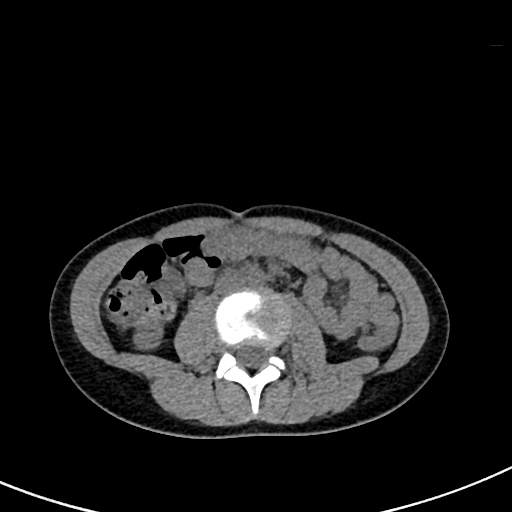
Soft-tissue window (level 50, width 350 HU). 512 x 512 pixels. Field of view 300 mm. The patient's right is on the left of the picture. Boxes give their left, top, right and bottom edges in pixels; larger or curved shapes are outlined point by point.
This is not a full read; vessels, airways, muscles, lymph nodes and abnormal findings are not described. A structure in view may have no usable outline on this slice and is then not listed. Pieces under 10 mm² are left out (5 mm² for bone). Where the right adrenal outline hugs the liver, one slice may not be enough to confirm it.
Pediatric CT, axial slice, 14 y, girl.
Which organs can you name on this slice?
Small intestine, large intestine and right kidney.
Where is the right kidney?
Outline (149, 321) (155, 321) (162, 326) (162, 340) (159, 345) (155, 348) (148, 351) (141, 351) (133, 345) (131, 337) (134, 330) (138, 326).
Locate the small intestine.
Outline (261, 239) (307, 241) (321, 249) (331, 246) (353, 258) (376, 279) (379, 294) (389, 292) (393, 297) (395, 306) (392, 311) (399, 317) (397, 331) (373, 333) (375, 329) (372, 328) (364, 334) (358, 328) (348, 339) (327, 333) (304, 299) (303, 289) (308, 276) (304, 271) (273, 256) (251, 255) (238, 261) (228, 260) (233, 250) with a hole (343, 277) (350, 281) (349, 299) (338, 312) (323, 302) (323, 296) (328, 290) (328, 278) (338, 281).
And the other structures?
Large intestine: outline (234, 223) (300, 234) (311, 239) (263, 237) (235, 247) (215, 271) (211, 285) (188, 290) (169, 323) (150, 319) (125, 334) (118, 333) (111, 326) (104, 315) (102, 302) (122, 265) (133, 253) (163, 238); outline (385, 332) (395, 332) (397, 334) (395, 339) (385, 349) (368, 352) (362, 350) (357, 344) (360, 335) (371, 336)
Bones: outline (242, 292) (250, 292) (259, 297) (259, 306) (252, 310) (248, 310) (243, 315) (243, 318) (251, 326) (252, 325) (261, 331) (265, 337) (260, 338) (256, 334) (253, 334) (238, 342) (229, 343) (224, 340) (220, 334) (217, 326) (216, 313) (218, 307) (224, 299) (233, 294); outline (227, 353) (234, 358) (235, 365) (244, 371) (250, 378) (258, 374) (269, 365) (272, 365) (273, 364) (269, 360) (272, 357) (280, 359) (283, 363) (283, 368) (275, 364) (272, 365) (279, 371) (279, 375) (274, 380) (268, 381) (262, 387) (259, 393) (257, 411) (255, 413) (252, 409) (250, 396) (242, 384) (237, 381) (228, 380) (223, 376) (217, 376) (216, 372) (220, 361)
Skin surface: outline (193, 202) (234, 209) (263, 204) (314, 208) (365, 224) (404, 246) (429, 271) (447, 308) (447, 344) (432, 375) (407, 401) (386, 415) (347, 429) (314, 435) (254, 435) (219, 439) (178, 437) (137, 427) (103, 410) (75, 385) (56, 353) (49, 324) (50, 299) (56, 281) (67, 263) (102, 234) (149, 212)